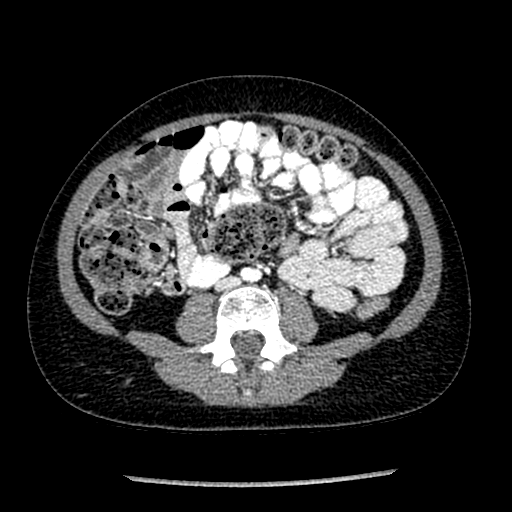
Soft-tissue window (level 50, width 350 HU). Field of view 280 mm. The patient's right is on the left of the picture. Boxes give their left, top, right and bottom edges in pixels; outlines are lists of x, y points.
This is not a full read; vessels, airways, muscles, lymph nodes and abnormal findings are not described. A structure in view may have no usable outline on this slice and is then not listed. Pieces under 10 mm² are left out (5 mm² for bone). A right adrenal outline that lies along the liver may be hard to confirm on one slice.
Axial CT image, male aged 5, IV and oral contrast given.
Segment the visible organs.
| Structure | Location |
|---|---|
| Large intestine | outline (112, 173) (120, 176) (137, 196) (134, 228) (142, 243) (141, 259) (150, 277) (149, 291) (144, 295) (134, 295) (132, 307) (119, 315) (110, 315) (99, 309) (94, 301) (93, 288) (78, 263) (80, 219) (94, 194); outline (256, 201) (268, 202) (281, 209) (285, 217) (283, 238) (270, 253) (253, 263) (236, 265) (221, 261) (210, 248) (210, 229) (214, 220) (219, 214) (233, 206); left=276, top=233, right=299, bottom=257; outline (289, 125) (294, 125) (302, 131) (315, 130) (320, 137) (333, 135) (341, 143) (355, 146) (359, 151) (357, 162) (353, 167) (344, 169) (333, 162) (322, 161) (314, 155) (305, 156) (297, 150) (291, 151) (285, 149) (281, 145) (278, 135) (285, 126); left=356, top=295, right=389, bottom=319 |
| Small intestine | outline (230, 119) (272, 128) (279, 147) (285, 152) (297, 153) (318, 165) (331, 164) (360, 177) (373, 176) (387, 186) (389, 198) (403, 207) (403, 219) (409, 231) (407, 241) (400, 246) (405, 260) (400, 283) (394, 290) (356, 293) (355, 303) (349, 311) (335, 312) (315, 304) (311, 289) (300, 289) (282, 281) (277, 275) (278, 268) (295, 256) (306, 240) (324, 238) (332, 246) (340, 235) (334, 222) (316, 224) (306, 219) (305, 212) (314, 198) (300, 187) (283, 189) (270, 185) (266, 178) (260, 178) (261, 163) (258, 160) (253, 163) (252, 180) (260, 191) (259, 198) (232, 203) (215, 214) (216, 196) (230, 176) (225, 170) (218, 176) (209, 168) (203, 175) (206, 187) (201, 206) (195, 214) (199, 240) (218, 261) (229, 267) (228, 273) (205, 289) (187, 288) (174, 295) (162, 290) (160, 274) (148, 269) (143, 256) (140, 195) (118, 171) (118, 166) (130, 152) (153, 138) |
| Skeleton | outline (243, 287) (257, 288) (275, 304) (274, 298) (277, 299) (275, 307) (279, 314) (278, 328) (281, 336) (296, 349) (273, 361) (271, 369) (263, 369) (262, 364) (271, 361) (260, 354) (266, 342) (264, 335) (252, 328) (236, 330) (229, 339) (234, 351) (234, 356) (230, 359) (236, 369) (233, 372) (223, 372) (220, 364) (217, 366) (212, 362) (214, 354) (211, 351) (200, 350) (213, 342) (216, 337) (218, 306) (221, 299) (225, 300) (229, 292) |
| Outer skin contour | outline (230, 75) (289, 76) (339, 92) (371, 113) (403, 143) (439, 193) (455, 227) (465, 261) (471, 304) (470, 331) (467, 350) (455, 378) (436, 400) (416, 413) (343, 429) (209, 433) (140, 429) (118, 425) (74, 408) (52, 389) (40, 371) (28, 333) (28, 277) (40, 229) (67, 177) (111, 126) (143, 102) (181, 84) |